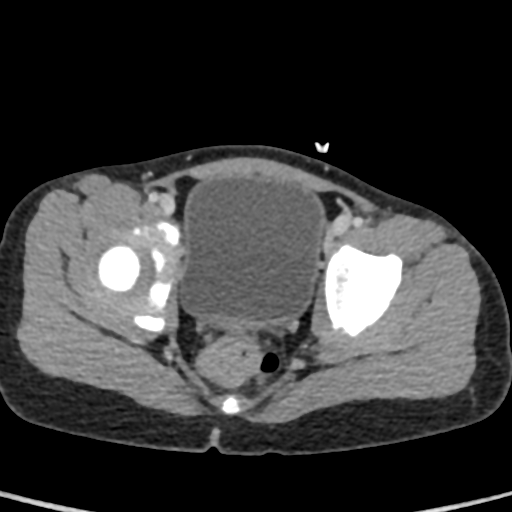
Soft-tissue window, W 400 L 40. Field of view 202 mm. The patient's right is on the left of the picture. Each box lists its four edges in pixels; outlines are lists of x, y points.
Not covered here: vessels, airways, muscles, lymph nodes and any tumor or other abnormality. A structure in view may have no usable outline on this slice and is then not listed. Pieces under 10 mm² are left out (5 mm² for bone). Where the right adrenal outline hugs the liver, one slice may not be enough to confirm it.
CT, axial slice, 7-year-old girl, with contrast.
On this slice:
- Right femoral head: left=99, top=247, right=139, bottom=291; 2.3 cm²
- Urinary bladder: outline (227, 175) (261, 176) (293, 182) (313, 192) (321, 204) (323, 223) (313, 291) (305, 307) (289, 319) (254, 323) (203, 317) (187, 311) (182, 305) (188, 196) (197, 184); 28.7 cm²
- Rectum: outline (227, 335) (253, 336) (258, 339) (263, 348) (274, 349) (281, 360) (279, 369) (267, 378) (250, 379) (232, 388) (222, 387) (202, 377) (194, 368) (196, 356) (206, 346); 5.3 cm²
- Uterus and cervix: left=216, top=321, right=248, bottom=332
- Other bones: left=134, top=316, right=164, bottom=331; left=149, top=282, right=169, bottom=308; left=152, top=249, right=164, bottom=271; left=158, top=222, right=178, bottom=244; left=223, top=397, right=238, bottom=412; outline (344, 245) (373, 256) (393, 254) (401, 260) (400, 280) (387, 307) (374, 322) (353, 336) (342, 327) (333, 326) (325, 292) (328, 264)
- Skin surface: outline (220, 144) (273, 146) (327, 162) (386, 192) (432, 210) (454, 226) (487, 261) (510, 298) (510, 303) (507, 303) (511, 321) (511, 387) (507, 394) (510, 398) (476, 423) (431, 437) (341, 453) (255, 457) (174, 453) (96, 441) (35, 425) (1, 405) (0, 237) (4, 224) (1, 220) (31, 190) (59, 176)